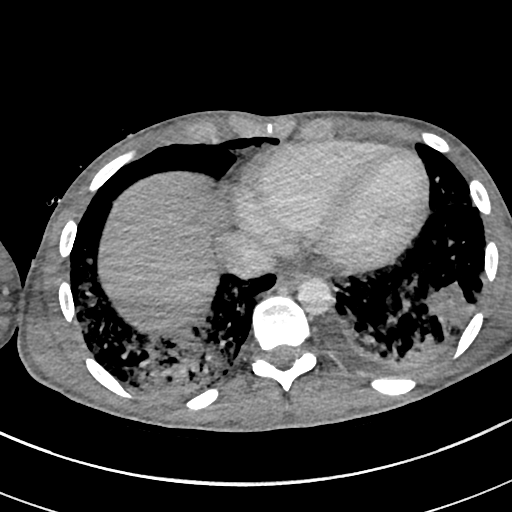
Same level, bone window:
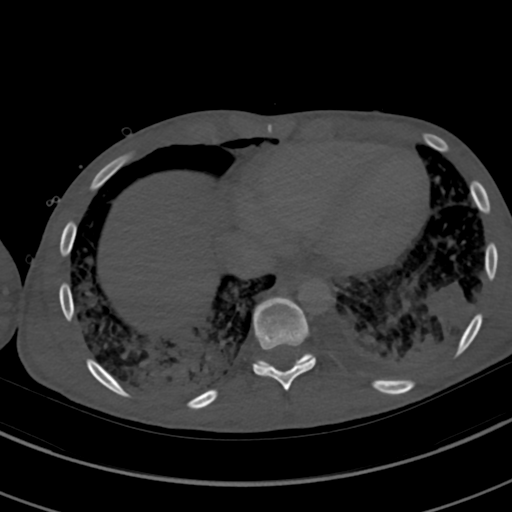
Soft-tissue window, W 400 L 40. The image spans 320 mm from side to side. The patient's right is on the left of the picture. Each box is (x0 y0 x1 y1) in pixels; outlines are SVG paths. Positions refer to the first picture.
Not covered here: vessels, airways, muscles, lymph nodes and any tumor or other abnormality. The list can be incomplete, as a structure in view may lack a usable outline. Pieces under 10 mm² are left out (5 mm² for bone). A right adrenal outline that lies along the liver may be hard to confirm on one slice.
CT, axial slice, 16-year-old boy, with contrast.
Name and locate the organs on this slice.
Spinal canal: (272 345 294 367)
Right lung: outline M239 138L266 140L258 145L232 149L230 151L234 161L218 178L200 171L172 169L152 173L126 187L111 201L97 245L94 280L102 292L98 294L93 291L94 281L91 278L73 291L70 253L78 225L93 197L112 176L123 166L157 148L172 144L218 145Z; outline M103 306L111 309L129 327L130 335L122 342L124 350L120 354V357L125 360L130 355L134 356L138 359L134 365H125L118 368L107 362H101L97 358L101 348L88 338L93 326V320L90 317H87L85 312L90 309L100 310Z; outline M226 274L243 281L253 280L267 274L271 277V286L253 296L254 303L251 309V323L245 339L239 345L230 336L226 337L223 329L216 330L212 324L214 298L220 284V279Z with a hole M243 302L246 305V309L243 313H240L235 309V305Z
Left lung: outline M417 144H425L444 155L465 179L471 202L483 224V270L481 288L472 301L465 298L456 282L430 290L421 301L427 314L437 320L442 336L438 339L431 333H416L411 346L400 353L377 341L370 327L358 330L351 315L338 312L336 296L353 278L365 279L397 264L420 233L430 212V182L416 151Z with a hole M403 296L412 303L407 311L401 309Z
Heart: outline M311 141L385 143L406 148L418 156L427 177L428 212L395 259L360 271L305 263L273 251L240 226L232 207L231 190L245 166L268 148Z
Esophagus: (278 271 300 292)
Liver: outline M165 172H191L216 182L226 181L230 186L231 210L245 244L236 265L218 274L212 299L198 320L172 329L142 331L116 310L100 281V243L115 200L140 180Z
Skeleton: (59 221 76 256); (59 282 74 321); outline M88 358L92 359L100 365L130 396H121L100 383L87 368L86 360Z; outline M129 153H131V157L101 185L94 190L90 189V185L95 175L105 165L116 158Z; outline M209 389H214L217 391V396L211 403L199 409H192L187 405V403L190 400Z; outline M305 353H310L315 357V364L307 371L296 376L287 390H285L283 386L272 377L258 375L254 372L252 367V364L257 360H263L272 365L276 369L283 372L291 368L296 360L299 359Z; (253 296 309 349); (372 379 414 395); (423 133 448 151); outline M479 313L482 315V322L478 332L469 345L459 355L455 357L462 334L474 316Z; (470 180 490 213); (485 242 498 280)
Outer skin contour: outline M208 110H235L264 116L315 110L382 112L428 122L459 140L481 163L510 207V357L433 395L391 411L344 423L274 431H192L137 423L76 403L37 381L25 368L16 349L0 342L1 247L19 267L24 268L38 248L55 204L94 160L134 132L170 118Z